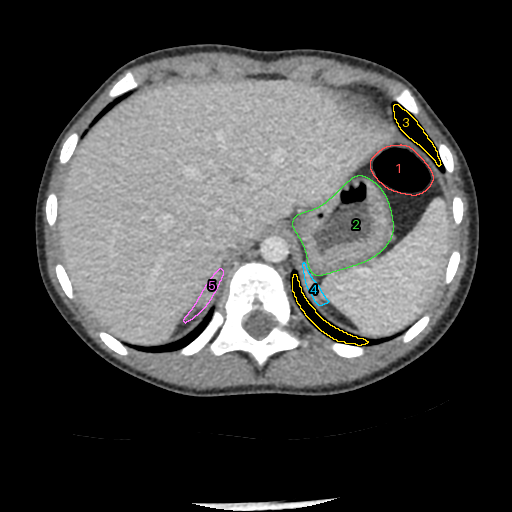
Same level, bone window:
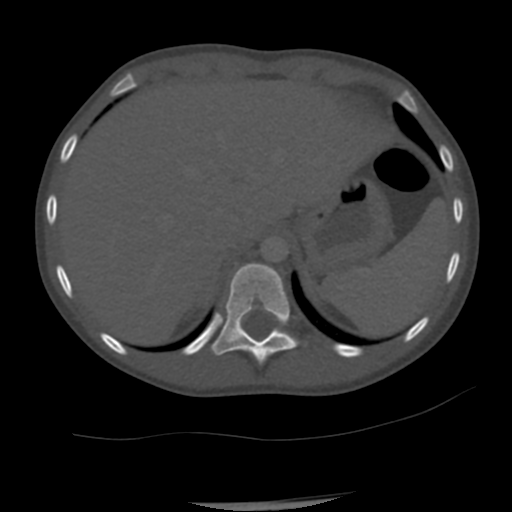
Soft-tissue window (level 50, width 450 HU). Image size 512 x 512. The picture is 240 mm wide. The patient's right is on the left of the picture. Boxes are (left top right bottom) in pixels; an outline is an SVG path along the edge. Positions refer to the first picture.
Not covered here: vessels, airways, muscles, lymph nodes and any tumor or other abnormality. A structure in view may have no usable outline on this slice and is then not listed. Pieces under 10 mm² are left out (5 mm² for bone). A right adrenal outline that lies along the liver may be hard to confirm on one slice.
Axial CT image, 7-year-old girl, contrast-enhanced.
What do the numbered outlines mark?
1: large intestine
2: stomach
3: left lung
4: left adrenal gland
5: right adrenal gland
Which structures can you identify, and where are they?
- Spinal canal: (242 309 274 338)
- Right lung: outline M204 321L205 323L201 330L186 345L176 349L169 350L155 349L157 347L166 346L168 344H172L181 340L191 332H193Z
- Left lung: outline M293 274H296L297 279L299 281V285L301 287V291L308 302L324 320L336 328L358 338H363L368 342L361 345H357L354 343H345L343 341H337L321 331L305 315L296 301V298L292 291Z; outline M394 104H398L403 109L406 110L423 129V131L432 142L437 151V155L441 164L439 166L418 144L409 138L400 129L394 118Z
- Liver: outline M242 78L287 79L332 88L353 111L385 125L392 139L323 199L293 211L236 247L213 270L165 342L139 345L125 341L106 330L89 314L64 261L59 206L70 162L84 137L101 117L123 99L147 86L176 80Z
- Spleen: outline M438 196L444 199L447 209L449 243L437 293L426 310L404 327L383 336L361 333L326 296L322 288L324 279L331 274L364 266L384 255L412 230L429 203Z
- Stomach: outline M357 175L375 182L385 194L393 221L391 238L379 253L364 262L315 275L308 267L304 247L292 226L293 218L324 203Z
- Large intestine: (370 144 433 195)
- Right adrenal gland: outline M219 268L223 270V275L211 299L197 315L185 323L183 321L184 317L196 302L207 282Z
- Left adrenal gland: (302 262 329 305)
- Skeleton: (45 194 57 225); (55 265 72 297); (60 134 77 163); (100 332 127 355); (110 73 136 96); outline M216 312L221 315L223 321L217 327L206 343L195 353L189 355L182 353V350L205 330L213 319Z; outline M248 263L264 264L277 272L287 298L289 317L282 324L271 312L263 308V303L255 296L251 302L252 309L241 320L242 328L258 341L274 328H278L298 342L291 349L270 354L261 363L246 350L235 349L216 355L211 349L226 321L225 305L233 275L241 266Z; (332 344 362 358); (397 90 417 113); (403 316 429 342); (439 145 453 171); (446 251 460 282); (452 197 463 223)
- Outer skin contour: outline M195 44L257 50L315 49L369 60L406 80L449 133L465 160L475 190L477 257L471 284L457 315L441 337L417 358L377 381L340 393L189 395L159 387L115 366L94 351L60 313L42 279L36 248L38 191L56 141L79 110L122 66L150 52Z